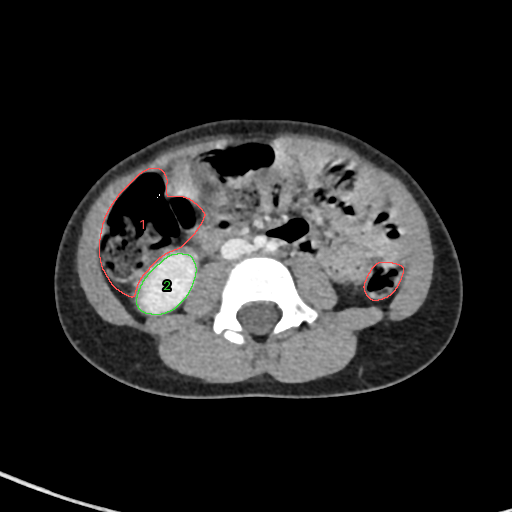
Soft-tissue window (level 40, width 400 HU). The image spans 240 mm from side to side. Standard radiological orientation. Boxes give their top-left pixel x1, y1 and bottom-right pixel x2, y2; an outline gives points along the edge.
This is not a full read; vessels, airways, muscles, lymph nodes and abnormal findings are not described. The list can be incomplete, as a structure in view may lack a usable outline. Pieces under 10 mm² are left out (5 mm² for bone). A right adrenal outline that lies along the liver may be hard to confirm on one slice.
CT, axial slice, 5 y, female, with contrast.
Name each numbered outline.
1: large bowel
2: right kidney
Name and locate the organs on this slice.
- Large bowel: outline [148, 168, 159, 168, 164, 172, 168, 196, 189, 198, 205, 215, 195, 233, 181, 247, 166, 253, 149, 268, 131, 297, 116, 289, 102, 269, 99, 239, 104, 217, 113, 201, 139, 173]; x1=363 y1=262 x2=403 y2=300
- Right kidney: outline [177, 253, 190, 255, 195, 263, 195, 277, 188, 294, 174, 309, 165, 313, 151, 314, 141, 311, 136, 304, 136, 297, 142, 281, 164, 258]
- Small bowel: outline [256, 138, 295, 140, 325, 146, 365, 168, 388, 193, 405, 226, 409, 241, 407, 264, 378, 259, 368, 268, 360, 285, 336, 283, 316, 262, 264, 232, 266, 228, 289, 218, 288, 213, 263, 215, 229, 236, 211, 254, 200, 256, 194, 253, 188, 245, 204, 224, 207, 212, 187, 194, 168, 193, 166, 164, 173, 158, 220, 144]
- Bone: outline [253, 258, 272, 259, 284, 266, 299, 298, 316, 313, 316, 316, 311, 322, 304, 319, 297, 326, 276, 333, 274, 329, 283, 315, 279, 305, 271, 300, 247, 301, 236, 312, 235, 317, 241, 327, 236, 333, 243, 341, 235, 343, 224, 336, 226, 328, 216, 333, 214, 322, 221, 309, 222, 294, 232, 270, 241, 262]
- Body surface (skin): outline [234, 118, 295, 119, 338, 128, 391, 157, 422, 188, 451, 238, 462, 279, 462, 303, 455, 330, 444, 349, 427, 366, 393, 385, 351, 395, 191, 399, 150, 393, 122, 383, 96, 368, 75, 349, 58, 316, 54, 273, 64, 229, 78, 203, 107, 170, 144, 146, 190, 126]